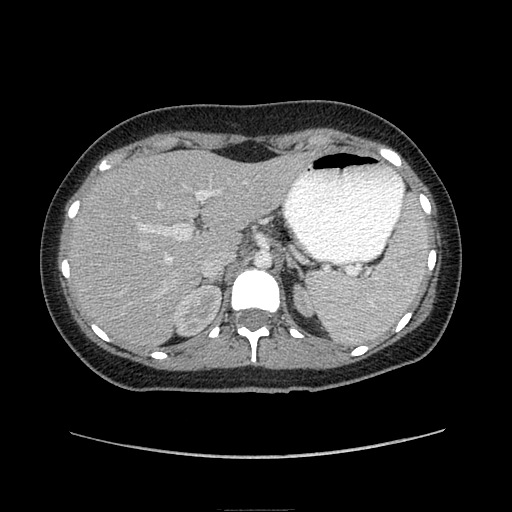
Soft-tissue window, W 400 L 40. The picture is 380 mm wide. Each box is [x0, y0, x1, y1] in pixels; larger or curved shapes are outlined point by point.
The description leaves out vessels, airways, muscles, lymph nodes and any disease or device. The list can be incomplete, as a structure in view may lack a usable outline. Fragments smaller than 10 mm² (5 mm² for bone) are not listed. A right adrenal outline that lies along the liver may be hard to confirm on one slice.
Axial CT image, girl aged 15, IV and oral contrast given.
Structures:
Vertebral canal: outline 252,308 259,309 263,315 263,321 261,325 255,329 250,329 246,327 242,321 242,316 244,312
Liver: outline 181,150 204,150 242,163 266,161 300,152 310,152 311,155 293,176 280,203 242,229 232,256 221,265 218,275 204,278 178,297 172,310 173,331 170,336 157,346 139,345 105,330 85,308 72,274 72,239 84,203 100,178 133,160
Spleen: outline 411,192 418,200 427,234 426,264 413,297 400,317 380,335 358,344 335,341 316,311 306,284 306,274 311,270 326,269 359,277 373,270 386,253 405,197
Stomach: outline 343,147 377,153 404,182 401,207 381,254 351,265 327,263 306,252 290,233 282,214 284,200 302,168 318,154
Left adrenal: outline 286,254 288,254 298,265 303,273 303,278 301,278 295,266 292,267 294,278 291,276 286,260
Right kidney: outline 203,285 214,285 220,289 221,299 219,308 213,319 202,330 193,335 180,335 176,331 175,327 175,315 178,304 186,294
Left kidney: outline 298,285 301,286 307,292 313,307 313,313 308,317 303,315 294,305 294,288
Bone: [61, 260, 69, 276]; [68, 201, 79, 217]; [92, 325, 108, 341]; [99, 161, 109, 170]; [151, 351, 166, 359]; [209, 327, 219, 337]; outline 245,271 254,273 264,271 275,280 279,291 279,304 274,311 258,307 247,307 243,309 235,309 232,307 232,287 236,278; outline 241,327 245,327 252,332 262,327 265,327 268,331 267,335 261,335 257,339 254,361 252,361 251,357 252,348 250,341 246,336 238,333 238,329; [290, 329, 302, 337]; [352, 345, 367, 355]; outline 383,149 390,150 395,153 399,157 400,164 398,166 395,165 385,158 380,152; [396, 313, 411, 331]; [419, 194, 430, 212]; [427, 250, 435, 269]
Body surface (skin): outline 293,100 342,102 376,114 403,132 439,177 457,219 461,274 451,316 436,344 423,357 407,365 346,385 315,391 137,391 115,385 98,375 71,349 57,329 42,289 40,245 44,221 65,176 94,141 138,114 186,104 269,104